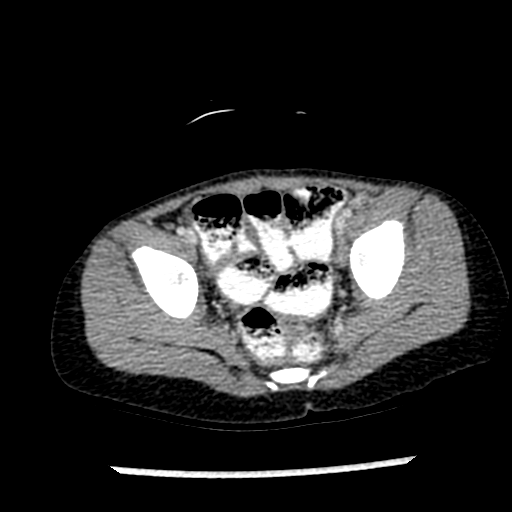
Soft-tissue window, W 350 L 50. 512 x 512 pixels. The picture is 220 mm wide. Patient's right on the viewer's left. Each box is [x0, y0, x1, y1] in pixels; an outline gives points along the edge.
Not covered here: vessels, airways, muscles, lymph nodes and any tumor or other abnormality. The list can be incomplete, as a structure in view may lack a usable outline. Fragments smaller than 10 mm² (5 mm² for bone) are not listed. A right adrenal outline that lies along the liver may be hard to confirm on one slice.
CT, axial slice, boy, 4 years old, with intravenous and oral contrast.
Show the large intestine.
Outline 280,183 334,184 348,190 351,195 332,215 330,261 334,275 328,306 321,317 293,338 284,362 269,366 258,363 246,351 220,285 208,273 196,231 185,222 181,211 205,194; 36.0 cm².
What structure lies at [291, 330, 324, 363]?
Rectum.
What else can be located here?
- Bones: outline 142,246 178,257 193,269 198,291 194,307 186,317 174,317 168,314 147,291 132,256; [269, 384, 275, 389]; [271, 368, 308, 383]; [308, 371, 325, 387]; outline 387,220 395,220 402,226 404,257 401,271 390,292 377,299 367,295 358,285 350,265 350,253 354,242 361,235
- Skin surface: outline 251,168 316,168 402,179 431,186 458,200 485,232 510,285 510,301 489,354 473,367 378,405 255,425 219,424 175,417 86,395 66,384 52,359 52,315 64,277 94,235 115,217 150,200 223,174